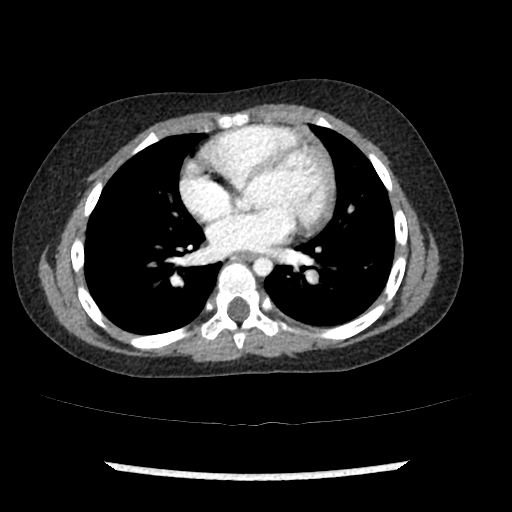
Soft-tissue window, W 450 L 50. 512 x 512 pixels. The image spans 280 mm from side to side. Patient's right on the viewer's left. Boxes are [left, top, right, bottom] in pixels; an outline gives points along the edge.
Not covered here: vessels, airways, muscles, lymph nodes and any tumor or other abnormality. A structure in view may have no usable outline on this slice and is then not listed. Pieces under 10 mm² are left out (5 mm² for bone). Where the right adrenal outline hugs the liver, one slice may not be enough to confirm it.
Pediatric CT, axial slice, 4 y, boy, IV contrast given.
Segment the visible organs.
| Organ or tissue | Where |
|---|---|
| Spinal canal | [228, 298, 249, 320] |
| Right lung | outline 182,134 202,136 181,162 177,190 181,203 201,229 203,240 196,247 192,243 177,245 174,249 178,254 152,259 145,267 169,265 169,274 164,280 172,288 183,290 186,284 184,269 220,265 201,310 188,323 160,333 135,333 109,319 90,292 84,269 86,229 104,187 121,166 145,148 169,136; about 50.4 cm² on this slice |
| Left lung | outline 313,126 340,134 369,161 387,193 393,220 393,256 381,290 360,313 329,325 307,323 285,313 264,286 264,281 277,266 288,266 291,272 284,275 290,283 295,276 299,279 301,298 305,300 303,277 308,286 323,285 332,290 329,284 321,281 320,273 324,268 339,271 336,265 327,265 317,259 322,252 320,245 315,245 310,253 299,248 328,225 334,216 338,198 332,156 312,130 with a hole 350,201 356,208 347,214 345,209; about 36.6 cm² on this slice |
| Heart | outline 282,122 298,122 306,126 329,157 335,188 329,219 317,233 291,246 251,249 218,242 197,222 182,198 179,181 184,161 202,141 221,131 251,124; about 48.2 cm² on this slice |
| Esophagus | [238, 251, 256, 262] |
| Skeleton | [70, 240, 83, 271]; outline 79,288 83,288 96,305 100,312 101,320 104,327 95,322 83,308 78,297; [84, 183, 101, 215]; outline 180,329 182,329 183,333 185,334 183,337 158,348 140,348 136,347 131,342 134,338 156,334 164,334; [134, 133, 157, 152]; outline 232,264 240,264 250,272 254,282 254,290 258,295 259,310 271,321 277,323 278,330 273,335 267,335 256,326 242,327 244,320 250,313 250,309 249,304 241,296 235,296 230,300 226,308 228,317 235,323 236,327 232,330 228,328 222,329 213,339 208,339 202,335 201,327 218,310 216,297 220,292 220,276 223,270; [219, 114, 247, 127]; [234, 333, 245, 348]; [263, 298, 270, 308]; [281, 323, 289, 329]; [317, 117, 330, 126]; outline 380,305 383,306 383,310 379,316 367,327 357,333 343,339 333,339 322,336 322,334 328,330 352,322; outline 370,154 373,154 388,171 392,184 390,190 384,184 376,171 370,159; outline 401,257 405,261 404,272 398,288 392,297 388,299 386,286 394,264; [395, 211, 407, 244] |
| Outer skin contour | outline 310,78 353,84 388,101 417,131 445,180 459,221 463,261 455,297 443,317 430,330 391,355 342,371 156,378 125,375 92,365 61,348 38,328 24,309 16,288 12,263 14,226 34,175 72,124 95,108 131,96 160,92 223,92 |